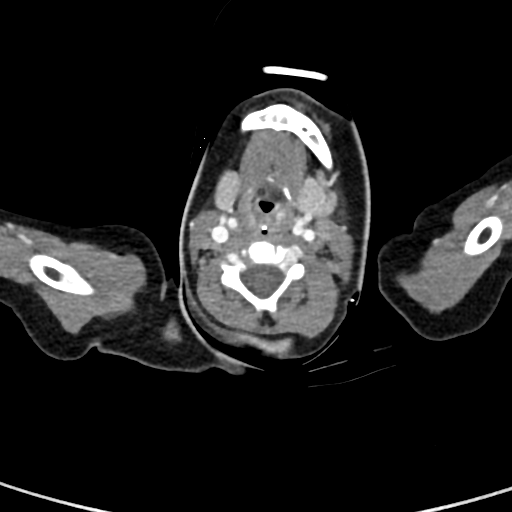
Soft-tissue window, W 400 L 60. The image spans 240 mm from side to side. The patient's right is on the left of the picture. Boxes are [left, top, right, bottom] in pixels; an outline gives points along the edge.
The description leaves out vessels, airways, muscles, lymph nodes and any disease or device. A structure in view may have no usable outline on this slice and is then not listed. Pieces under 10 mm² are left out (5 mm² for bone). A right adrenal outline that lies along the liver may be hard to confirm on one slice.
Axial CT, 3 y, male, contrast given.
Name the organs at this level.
Vertebral canal and esophagus.
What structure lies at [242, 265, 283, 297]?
Vertebral canal.
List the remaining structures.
Esophagus: [253, 223, 274, 239]
Bone: outline 35,256 48,256 70,266 89,285 91,291 89,293 73,293 57,289 47,284 35,274 30,265 32,258; outline 255,242 267,242 275,247 296,247 298,249 295,261 302,266 303,273 287,285 278,297 273,310 257,308 237,290 225,285 222,281 222,267 230,263 229,256 232,254 243,265 239,273 240,281 253,295 260,299 265,299 278,289 286,277 286,270 274,263 259,263 254,261 248,250; outline 276,104 283,104 292,108 308,118 317,127 330,154 331,163 329,166 322,163 312,150 291,131 270,127 245,129 242,126 244,119 249,114; [465, 217, 501, 254]
Body surface (skin): outline 281,86 303,90 355,126 369,172 372,232 379,241 402,232 427,207 510,156 511,280 508,283 510,287 488,319 466,334 433,339 411,327 378,290 369,285 352,304 333,342 320,353 308,357 258,360 232,368 177,372 106,353 61,359 42,350 17,318 0,303 1,209 78,226 129,226 147,236 170,259 176,251 192,182 219,125 242,101